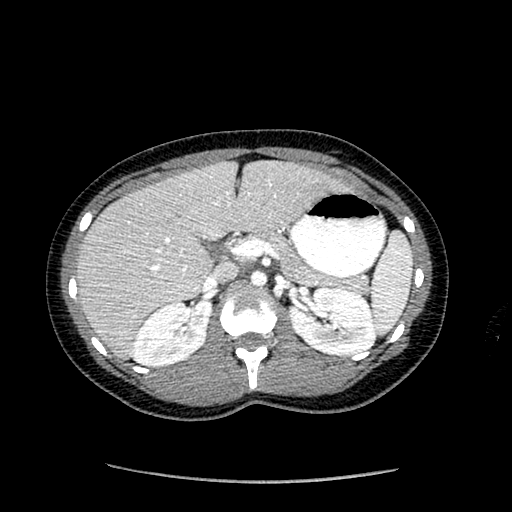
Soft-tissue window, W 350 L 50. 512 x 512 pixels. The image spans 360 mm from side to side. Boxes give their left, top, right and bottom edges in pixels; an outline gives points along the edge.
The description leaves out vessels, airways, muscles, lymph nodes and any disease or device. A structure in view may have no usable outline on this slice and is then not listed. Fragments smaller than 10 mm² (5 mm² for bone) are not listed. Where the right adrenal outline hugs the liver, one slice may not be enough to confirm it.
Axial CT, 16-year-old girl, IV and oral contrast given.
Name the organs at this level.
Liver, right kidney, vertebral canal, pancreas, stomach, left kidney and spleen.
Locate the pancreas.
Outline (263, 232) (277, 232) (284, 236) (300, 260) (317, 274) (335, 279) (352, 279) (367, 274) (369, 277) (368, 294) (364, 295) (353, 289) (344, 287) (307, 285) (290, 280) (283, 272) (276, 250) (266, 241) (253, 235).
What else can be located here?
Liver: outline (262, 160) (311, 168) (335, 178) (348, 189) (321, 195) (284, 227) (268, 231) (230, 230) (217, 240) (204, 241) (203, 245) (214, 261) (198, 294) (188, 299) (165, 302) (153, 309) (135, 330) (128, 356) (116, 355) (89, 323) (78, 290) (78, 257) (93, 222) (109, 205) (125, 196) (218, 162) (237, 163) (234, 175) (234, 191) (237, 193) (243, 167)
Right kidney: outline (201, 300) (209, 301) (211, 309) (205, 339) (195, 351) (179, 361) (160, 366) (143, 365) (133, 358) (131, 349) (134, 339) (150, 316) (171, 303) (182, 302) (189, 307)
Vertebral canal: left=237, top=333, right=264, bottom=350
Stomach: outline (334, 193) (354, 194) (370, 201) (379, 208) (385, 221) (386, 237) (377, 259) (370, 268) (351, 277) (336, 277) (313, 269) (300, 256) (289, 236) (290, 228) (306, 210) (321, 198)
Left kidney: outline (322, 287) (348, 290) (365, 300) (374, 330) (374, 340) (369, 348) (348, 355) (334, 355) (312, 347) (298, 335) (290, 320) (289, 309) (298, 307) (310, 316) (318, 306) (313, 293)
Spleen: outline (395, 229) (405, 235) (411, 250) (411, 284) (407, 301) (400, 316) (385, 334) (379, 336) (372, 310) (371, 287) (376, 266) (386, 247) (390, 233)
Bone: left=68, top=279, right=77, bottom=297; left=80, top=213, right=91, bottom=230; left=92, top=338, right=105, bottom=353; left=134, top=366, right=146, bottom=373; left=220, top=299, right=276, bottom=336; outline (261, 346) (266, 348) (267, 353) (259, 363) (257, 370) (256, 385) (254, 387) (251, 387) (248, 381) (248, 371) (246, 364) (237, 355) (236, 350) (238, 348) (244, 348) (248, 351) (253, 351); left=353, top=351, right=367, bottom=359; left=391, top=324, right=403, bottom=341; left=404, top=217, right=413, bottom=231; left=415, top=269, right=423, bottom=285
Body surface (skin): outline (265, 128) (309, 130) (345, 140) (381, 162) (417, 195) (439, 230) (447, 257) (447, 301) (437, 338) (420, 363) (401, 382) (377, 399) (348, 411) (304, 413) (269, 405) (250, 405) (229, 415) (203, 421) (165, 419) (138, 411) (88, 379) (67, 356) (56, 336) (46, 299) (46, 265) (56, 229) (76, 197) (103, 172) (129, 156) (187, 136); left=487, top=318, right=499, bottom=341